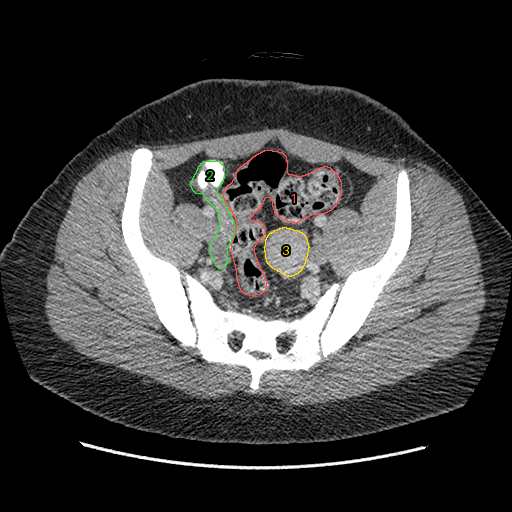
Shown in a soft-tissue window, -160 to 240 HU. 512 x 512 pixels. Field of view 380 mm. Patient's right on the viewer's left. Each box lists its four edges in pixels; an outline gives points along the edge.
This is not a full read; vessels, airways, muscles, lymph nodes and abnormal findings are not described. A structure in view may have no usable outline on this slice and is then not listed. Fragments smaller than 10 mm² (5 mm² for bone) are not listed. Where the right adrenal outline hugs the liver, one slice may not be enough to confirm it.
Axial CT, 14-year-old female, IV and oral contrast given.
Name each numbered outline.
1: large intestine
2: small intestine
3: uterus and cervix
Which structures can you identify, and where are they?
Small intestine: outline (208, 160) (218, 160) (224, 167) (224, 178) (217, 188) (217, 192) (234, 222) (233, 237) (227, 248) (228, 260) (226, 265) (222, 268) (218, 268) (215, 265) (209, 248) (218, 229) (219, 213) (201, 193) (195, 193) (190, 186) (191, 180) (200, 163)
Large intestine: outline (264, 150) (282, 152) (286, 156) (289, 174) (301, 176) (323, 166) (330, 167) (341, 181) (341, 192) (331, 210) (312, 214) (295, 223) (276, 215) (271, 199) (264, 199) (250, 219) (261, 222) (265, 228) (254, 252) (266, 286) (262, 293) (249, 295) (240, 290) (237, 282) (231, 254) (236, 219) (224, 201) (223, 192) (237, 169)
Uterus and cervix: left=264, top=227, right=309, bottom=276
Bones: outline (141, 148) (152, 154) (140, 202) (141, 236) (153, 256) (169, 262) (179, 272) (187, 298) (189, 320) (196, 332) (186, 275) (197, 281) (224, 312) (264, 322) (280, 320) (287, 324) (301, 320) (337, 284) (339, 288) (321, 328) (323, 331) (350, 274) (375, 265) (391, 243) (397, 180) (402, 171) (408, 179) (411, 209) (408, 248) (363, 323) (347, 341) (324, 356) (318, 339) (319, 351) (316, 353) (320, 358) (307, 369) (267, 369) (260, 375) (255, 389) (250, 386) (252, 376) (248, 367) (208, 361) (195, 345) (182, 344) (160, 321) (144, 279) (124, 241) (121, 225) (132, 156) with a hole (290, 328) (297, 330) (297, 339) (290, 350) (279, 354) (274, 338) with a hole (233, 329) (246, 335) (242, 348) (235, 353) (226, 342) (226, 335) with a hole (247, 349) (269, 352) (271, 358) (257, 361)
Skin surface: outline (215, 78) (288, 80) (341, 86) (377, 100) (401, 116) (438, 152) (510, 233) (510, 293) (499, 332) (479, 379) (459, 407) (407, 425) (349, 439) (269, 445) (210, 443) (149, 433) (109, 421) (53, 393) (32, 377) (16, 344) (2, 297) (1, 248) (64, 166) (95, 137) (145, 104) (188, 84)